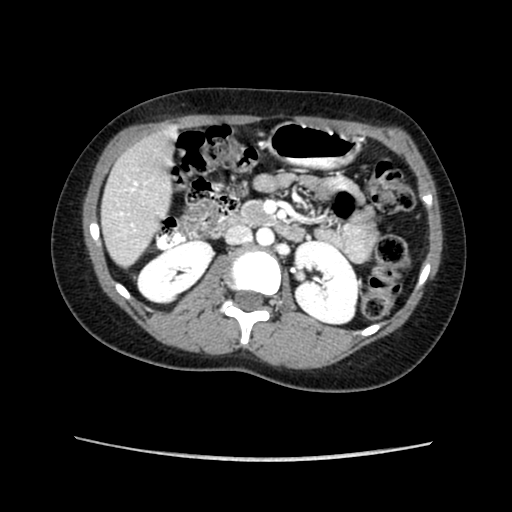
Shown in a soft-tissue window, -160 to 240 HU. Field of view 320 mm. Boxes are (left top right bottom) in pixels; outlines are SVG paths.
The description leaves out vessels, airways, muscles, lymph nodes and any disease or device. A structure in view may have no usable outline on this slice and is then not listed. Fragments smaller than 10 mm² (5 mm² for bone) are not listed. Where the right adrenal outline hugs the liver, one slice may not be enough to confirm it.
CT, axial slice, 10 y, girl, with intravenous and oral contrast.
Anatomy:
The liver is at outline M163 130L176 131L170 159L168 205L140 255L130 265L122 266L111 255L102 228L105 187L115 163L126 150Z. Right kidney at outline M188 241L206 242L213 251L211 260L202 275L192 285L180 291L172 301L159 303L145 297L138 288V275L142 269L166 250Z. The large intestine is at outline M215 123L230 124L238 141L255 146L259 152L257 164L237 178L239 182H248V193L241 199L239 208L220 218L204 237L187 239L161 250L156 244V236L164 218L167 215L178 216L186 209L185 194L176 189L172 180V164L179 153L175 148L178 134L183 129Z; (332 189 356 220); outline M388 233L396 234L405 240L409 248L410 265L403 271L402 287L391 307L381 317L371 319L363 314L361 304L369 290L370 271L377 265L374 256L376 242L380 236Z; (365 159 416 214). The duodenum is at (210 216 238 238); (274 224 304 241). Spinal canal: (234 291 262 310). Pancreas: (240 199 275 225). The small intestine is at outline M280 172L306 174L317 178L341 174L352 180L362 191L366 203L375 212L378 233L370 257L362 263H355L335 244L318 239L313 232L316 227L338 231L362 207L357 195L351 189L338 187L328 200H324L296 181L284 189L277 188L271 192H262L253 187L252 183L256 175H274Z. The stomach is at outline M289 122L316 125L349 134L359 143L357 154L349 163L331 168H306L289 163L275 155L268 144L271 131L275 127Z. The left kidney is at outline M308 241H321L332 245L343 255L354 272L357 281L355 309L353 316L344 323L332 324L316 319L308 314L295 298V290L302 283L296 277L295 254L297 248Z. The skeleton is at (90 223 99 239); (116 284 129 298); outline M228 301H230L233 306L240 309L243 312L265 310L269 314V317L266 320L256 321L252 325L246 343L241 342L242 331L239 322L234 317L227 315L222 310L223 305Z; (232 251 280 294); (361 325 379 335); (419 264 429 283); (423 195 431 204). Outer skin contour: outline M204 87L311 90L366 96L399 109L425 134L459 204L465 232L466 261L461 292L446 328L425 357L407 373L373 389L327 393L295 389L236 371L171 369L140 361L108 347L89 333L72 314L58 288L50 249L54 213L72 167L92 139L126 110L157 96Z.